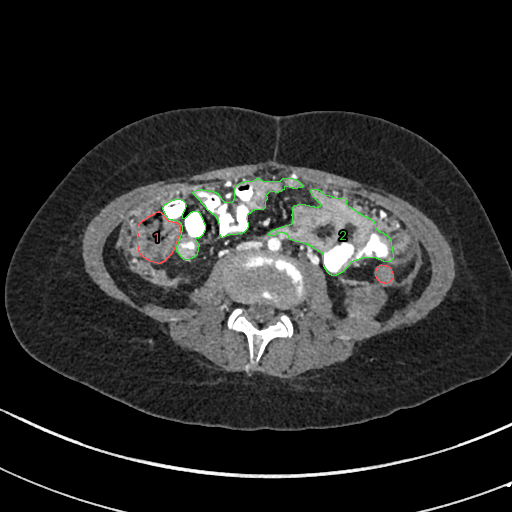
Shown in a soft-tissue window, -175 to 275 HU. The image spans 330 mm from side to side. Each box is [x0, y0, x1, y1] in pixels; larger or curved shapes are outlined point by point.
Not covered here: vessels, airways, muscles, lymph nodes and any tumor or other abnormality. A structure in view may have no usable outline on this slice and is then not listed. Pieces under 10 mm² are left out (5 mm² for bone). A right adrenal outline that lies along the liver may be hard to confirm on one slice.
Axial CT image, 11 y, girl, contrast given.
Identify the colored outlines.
1: large bowel
2: small bowel
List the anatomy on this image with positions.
- Small bowel: outline 174,199 181,199 185,202 186,206 182,214 183,218 192,211 198,211 205,224 205,230 203,234 195,239 199,244 197,254 189,259 183,259 176,251 176,246 182,230 181,224 176,220 168,219 162,209 164,204; outline 256,178 263,181 279,181 282,178 293,178 303,186 297,188 285,186 284,189 278,192 270,191 266,195 265,207 263,209 255,209 247,215 248,227 244,232 221,237 218,220 192,192 199,189 214,191 225,202 231,202 234,198 234,188 237,184 244,181 252,181; outline 311,189 318,189 336,198 345,198 348,206 373,220 375,227 390,238 393,258 383,261 375,257 363,257 352,261 342,272 331,275 323,266 320,251 289,239 283,232 268,235 270,231 292,222 294,205 320,205 311,194
- Large bowel: outline 158,211 161,212 169,221 176,222 180,225 179,236 172,253 160,263 149,261 143,257 139,253 137,246 137,225 142,220; outline 381,264 389,266 393,273 393,278 387,283 380,282 375,276 375,270 377,266
- Bone: outline 237,309 241,310 241,312 237,316 244,317 258,330 266,329 271,325 275,325 278,322 282,321 281,317 283,315 286,316 291,323 292,334 291,336 272,338 265,345 258,361 253,361 250,357 250,348 245,333 228,326 229,317; [246, 256, 272, 267]; [262, 291, 271, 298]; outline 279,259 293,266 303,276 305,282 302,288 295,289 290,282 291,279 289,276 282,276 278,273 275,262
- Body surface (skin): outline 205,106 233,106 276,115 318,110 355,112 392,122 433,145 470,185 510,260 510,360 489,375 420,405 353,427 298,432 239,432 162,419 114,401 35,360 20,344 10,326 2,289 16,247 38,210 73,167 116,131 161,112